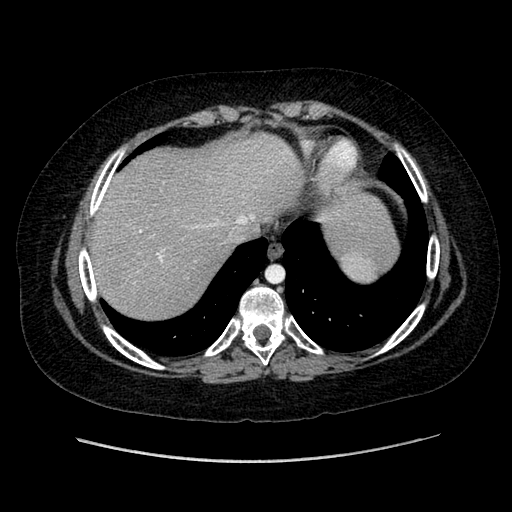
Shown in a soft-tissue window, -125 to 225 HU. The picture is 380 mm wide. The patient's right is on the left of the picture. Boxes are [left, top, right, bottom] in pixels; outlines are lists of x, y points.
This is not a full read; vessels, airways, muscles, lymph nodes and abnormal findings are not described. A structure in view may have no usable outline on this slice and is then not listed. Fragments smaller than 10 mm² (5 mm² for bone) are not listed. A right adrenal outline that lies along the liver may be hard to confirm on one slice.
CT, axial slice, girl, 13 years old, with intravenous and oral contrast.
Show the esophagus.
At [267, 242, 284, 259].
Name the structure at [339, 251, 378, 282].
Spleen.
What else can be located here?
- Liver: outline 242,128 258,128 276,134 296,150 306,175 306,187 298,205 262,236 238,244 197,300 185,311 163,320 146,320 117,310 100,291 91,240 98,212 120,170 151,149 161,146 194,148; outline 352,190 364,191 376,197 393,222 399,253 391,267 383,274 378,260 364,249 351,247 335,257 316,218 317,210 324,200
- Right lung: outline 260,238 267,242 263,267 240,295 233,314 217,338 198,351 166,355 135,343 116,329 104,310 105,304 121,316 139,322 163,322 182,316 201,300 236,249; outline 158,135 162,135 162,138 158,143 156,143 148,149 144,149 140,152 137,152 140,146
- Spinal canal: [254, 325, 269, 339]
- Left lung: outline 389,154 403,167 425,216 425,281 415,306 386,337 363,349 336,351 310,337 288,306 286,269 282,262 286,250 282,236 295,222 313,224 338,270 349,282 362,287 378,282 399,261 409,227 404,198 380,177 380,167
- Heart: [315, 131, 358, 191]
- Bones: [79, 250, 96, 299]; outline 122,147 125,149 123,157 119,159 99,205 91,213 90,205 97,181 113,153; outline 105,327 115,332 128,343 142,351 153,362 162,367 154,368 143,365 123,354 108,339 104,331; outline 232,319 239,322 239,327 236,334 231,339 228,345 217,353 213,355 206,355 208,349 220,337; [241, 287, 283, 364]; outline 290,317 292,317 300,329 321,350 320,353 310,351 305,347 302,347 287,331 285,324 286,320; outline 420,306 423,306 423,311 413,328 392,347 379,353 409,316; outline 398,145 405,150 407,156 417,169 421,177 423,185 425,187 425,200 423,200 420,197 414,183 396,150 396,147; [427, 235, 439, 277]
- Skin surface: outline 286,68 336,68 367,74 392,84 432,116 469,165 489,206 499,250 497,304 485,340 474,359 461,374 435,391 295,421 214,423 157,417 100,407 62,389 34,361 20,320 16,237 28,194 46,163 97,110 123,92 146,82 203,72 280,71